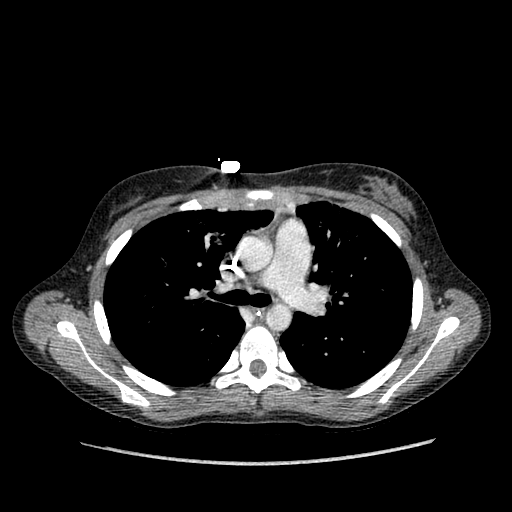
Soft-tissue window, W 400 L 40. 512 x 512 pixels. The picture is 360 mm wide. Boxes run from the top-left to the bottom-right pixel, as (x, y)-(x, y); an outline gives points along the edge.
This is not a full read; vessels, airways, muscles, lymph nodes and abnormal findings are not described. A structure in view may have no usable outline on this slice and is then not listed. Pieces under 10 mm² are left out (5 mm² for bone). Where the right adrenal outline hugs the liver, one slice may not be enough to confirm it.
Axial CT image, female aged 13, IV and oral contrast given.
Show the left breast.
Outline (332, 162) (374, 166) (401, 177) (413, 188) (425, 205) (428, 214) (427, 226) (423, 229) (415, 229) (374, 199) (352, 191) (317, 184) (308, 178) (307, 171) (311, 166); 18.5 cm².
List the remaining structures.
Right breast: outline (152, 173) (164, 173) (171, 176) (174, 180) (173, 188) (168, 192) (156, 195) (139, 203) (102, 229) (96, 229) (94, 227) (93, 221) (96, 211) (105, 195) (111, 189) (135, 176); 10.9 cm²
Right lung: outline (192, 210) (268, 210) (272, 213) (266, 225) (247, 229) (235, 246) (224, 254) (218, 266) (219, 277) (212, 289) (218, 295) (232, 290) (243, 290) (250, 295) (266, 294) (269, 302) (261, 307) (251, 304) (237, 307) (245, 325) (243, 332) (216, 373) (193, 385) (171, 385) (139, 370) (119, 350) (104, 309) (104, 287) (110, 267) (139, 230) (159, 218) with a hole (209, 231) (217, 231) (221, 235) (218, 243) (212, 242) (206, 249) (203, 236) with a hole (191, 287) (207, 289) (209, 299) (187, 300) (184, 297); 95.8 cm²
Spinal canal: (250, 359)-(265, 374)
Esophagus: (251, 308)-(266, 319)
Left lung: outline (316, 202) (327, 202) (370, 220) (401, 253) (411, 277) (411, 313) (399, 348) (372, 375) (347, 387) (325, 387) (310, 381) (294, 368) (280, 343) (297, 312) (314, 318) (324, 316) (327, 304) (333, 302) (332, 285) (310, 278) (319, 265) (314, 260) (316, 246) (297, 211) (299, 206) with a hole (328, 228) (332, 232) (329, 239) (325, 237) with a hole (343, 291) (348, 291) (350, 295) (343, 298) (341, 296); 78.7 cm²
Bones: outline (60, 321) (68, 321) (74, 325) (80, 341) (85, 349) (85, 352) (90, 359) (105, 374) (137, 392) (146, 399) (149, 404) (144, 406) (124, 401) (121, 397) (120, 388) (88, 361) (80, 345) (75, 340) (68, 337) (64, 337) (58, 331) (57, 324); outline (96, 302) (101, 305) (107, 322) (109, 330) (109, 339) (107, 343) (102, 339) (95, 322) (93, 309); outline (127, 231) (130, 232) (128, 240) (114, 259) (109, 263) (106, 263) (106, 255) (110, 246) (123, 233); outline (124, 367) (131, 368) (159, 382) (172, 393) (170, 395) (162, 395) (148, 391) (136, 383) (125, 372); (180, 199)-(201, 209); outline (256, 326) (261, 326) (269, 332) (275, 342) (276, 351) (283, 352) (291, 366) (290, 371) (285, 371) (278, 364) (275, 367) (276, 369) (283, 374) (296, 378) (299, 382) (299, 388) (293, 390) (285, 385) (274, 383) (256, 392) (241, 382) (232, 383) (221, 388) (217, 387) (216, 382) (219, 378) (232, 374) (242, 367) (238, 357) (237, 366) (234, 369) (230, 371) (222, 370) (234, 351) (238, 354) (240, 353) (240, 346) (244, 336) with a hole (256, 358) (262, 359) (267, 368) (259, 378) (254, 377) (249, 372) (250, 362); (248, 190)-(272, 198); outline (398, 359) (400, 361) (398, 366) (394, 372) (381, 385) (369, 393) (366, 393) (361, 396) (349, 397) (351, 394) (358, 390) (386, 366); outline (373, 214) (379, 216) (394, 229) (399, 236) (399, 244) (397, 244) (376, 224) (372, 219); outline (449, 317) (456, 317) (459, 320) (457, 327) (451, 333) (441, 338) (432, 347) (427, 357) (420, 366) (392, 392) (392, 394) (385, 402) (382, 403) (380, 399) (383, 395) (394, 384) (403, 379) (422, 359) (432, 345) (442, 322); (412, 280)-(423, 328)
Skin surface: outline (327, 162) (384, 168) (408, 183) (424, 202) (450, 258) (477, 286) (488, 303) (491, 323) (484, 343) (452, 379) (423, 400) (391, 417) (360, 427) (315, 427) (295, 423) (202, 423) (189, 427) (151, 427) (112, 415) (83, 401) (34, 364) (21, 350) (12, 325) (16, 306) (28, 291) (66, 263) (100, 200) (122, 180) (140, 172) (169, 166) (212, 165) (220, 174) (233, 176) (242, 169) (258, 173) (278, 172)